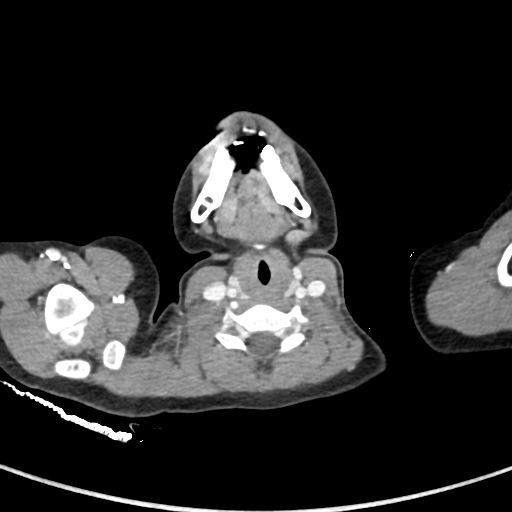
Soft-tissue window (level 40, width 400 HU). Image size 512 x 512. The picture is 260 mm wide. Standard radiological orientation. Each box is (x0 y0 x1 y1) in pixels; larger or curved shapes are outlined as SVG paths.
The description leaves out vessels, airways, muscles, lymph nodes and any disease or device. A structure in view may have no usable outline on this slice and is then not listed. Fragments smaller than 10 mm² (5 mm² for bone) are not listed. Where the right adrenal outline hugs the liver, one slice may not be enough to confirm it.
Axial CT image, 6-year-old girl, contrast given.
Anatomy:
Spinal canal: (244 332 280 355)
Esophagus: (254 285 278 301)
Skeleton: (45 284 93 344); (56 360 89 377); (103 341 124 368); outline M218 145H224L229 158L233 162L231 176L221 203L214 208L203 221L195 222L191 218V210L209 175L212 160L217 155Z; (216 332 245 349); outline M258 304L270 306L285 314L290 312L297 305L301 314L307 320L304 322H299L295 317L292 318L290 320V325L286 327L279 335L272 330L266 329L249 331L245 336H243L238 328L239 324L231 318L228 319L229 321L226 327L223 328L225 324L224 317L228 310L238 316Z; outline M266 145H270L274 149L280 159L282 169L297 188L300 195L309 205L310 213L307 217L297 215L286 205L279 204L275 200L266 179L262 175L260 167L263 162L260 155Z; (281 330 303 351); (497 244 510 286)
Outer skin contour: outline M237 113L252 114L292 138L321 170L335 205L336 254L343 275L345 299L353 317L383 354L384 362L379 373L345 393L284 407L177 413L142 419L98 413L32 391L2 375L1 240L83 243L108 236L127 238L145 249L155 264L163 290L167 294L172 293L189 264V257L176 238L172 221L178 182L193 156L225 120Z; outline M509 196L510 350L441 353L422 338L412 317L409 280L414 262L431 246L477 227Z